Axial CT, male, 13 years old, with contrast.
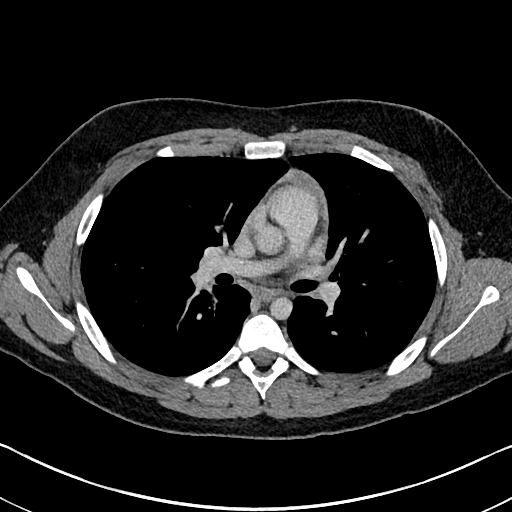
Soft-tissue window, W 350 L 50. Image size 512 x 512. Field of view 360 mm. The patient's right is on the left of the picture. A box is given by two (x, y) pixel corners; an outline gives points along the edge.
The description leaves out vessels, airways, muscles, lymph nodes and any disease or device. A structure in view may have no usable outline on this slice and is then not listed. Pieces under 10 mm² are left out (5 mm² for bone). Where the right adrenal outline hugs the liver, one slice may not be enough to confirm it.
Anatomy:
- Spinal canal: (253, 348)-(272, 365)
- Right lung: outline (201, 156) (271, 160) (273, 182) (247, 214) (232, 242) (228, 240) (224, 226) (234, 204) (232, 201) (221, 222) (213, 225) (221, 235) (221, 242) (208, 245) (203, 250) (197, 268) (189, 275) (193, 291) (186, 298) (175, 325) (177, 331) (192, 300) (204, 291) (210, 297) (207, 308) (215, 316) (218, 302) (214, 293) (214, 287) (218, 285) (216, 278) (220, 274) (228, 274) (232, 279) (230, 285) (241, 287) (249, 295) (249, 312) (235, 340) (210, 365) (192, 373) (168, 375) (130, 360) (105, 335) (86, 298) (82, 282) (82, 253) (102, 205) (121, 180) (155, 158)
- Left lung: outline (312, 154) (350, 156) (390, 174) (417, 203) (433, 252) (433, 296) (411, 338) (388, 361) (359, 371) (335, 371) (315, 365) (296, 348) (288, 333) (288, 321) (294, 301) (299, 296) (320, 300) (325, 305) (323, 315) (328, 318) (334, 314) (336, 301) (342, 292) (338, 282) (342, 271) (339, 270) (333, 280) (331, 274) (346, 255) (344, 247) (348, 237) (345, 235) (333, 254) (327, 256) (330, 209) (326, 192) (309, 171) (291, 160) (295, 156) with a hole (367, 225) (374, 233) (369, 234) (362, 244) (356, 246) (355, 244); (292, 280)-(314, 291)
- Heart: outline (284, 184) (309, 192) (319, 202) (327, 228) (323, 261) (305, 268) (288, 267) (271, 275) (239, 276) (229, 273) (226, 267) (228, 251) (249, 215)
- Thymus: outline (291, 168) (306, 173) (317, 182) (325, 197) (327, 220) (319, 199) (309, 190) (293, 183) (285, 182) (278, 185) (260, 203) (260, 201) (267, 191)
- Esophagus: outline (238, 280) (248, 281) (257, 286) (269, 288) (275, 292) (275, 297) (269, 303) (266, 303) (255, 297) (247, 288) (237, 282)
- Bones: outline (18, 268) (23, 268) (28, 272) (40, 293) (52, 309) (73, 325) (74, 328) (72, 330) (66, 327) (55, 316) (46, 303) (39, 296) (28, 290) (22, 284) (16, 271); outline (98, 196) (101, 196) (99, 210) (85, 239) (82, 242) (78, 243) (76, 238) (81, 219) (88, 206); outline (78, 304) (84, 307) (93, 318) (107, 344) (108, 349) (114, 360) (113, 361) (107, 359) (97, 349) (88, 337) (78, 315); (158, 147)-(172, 155); outline (259, 315) (267, 316) (276, 324) (287, 347) (292, 348) (316, 373) (310, 373) (304, 370) (284, 352) (280, 353) (265, 346) (260, 346) (245, 352) (240, 348) (240, 354) (236, 359) (214, 375) (208, 377) (201, 386) (186, 380) (190, 376) (221, 360) (232, 348) (238, 348) (245, 324); (213, 378)-(228, 385); outline (246, 356) (250, 359) (254, 366) (252, 373) (258, 377) (267, 377) (271, 374) (273, 372) (272, 366) (279, 357) (287, 362) (287, 367) (285, 370) (280, 373) (265, 390) (264, 397) (262, 397) (250, 377) (240, 367) (239, 363); (246, 142)-(283, 157); outline (355, 146) (365, 150) (384, 161) (391, 167) (391, 169) (390, 170) (378, 167) (364, 159) (353, 155) (352, 151); outline (422, 338) (425, 339) (424, 344) (415, 358) (402, 370) (394, 374) (389, 374) (388, 371) (393, 361) (413, 343); outline (430, 221) (432, 221) (437, 228) (443, 241) (446, 252) (447, 265) (445, 277) (442, 282) (440, 281) (438, 274) (434, 248) (430, 236); outline (488, 286) (493, 286) (498, 291) (498, 298) (495, 301) (487, 303) (478, 308) (463, 327) (432, 355) (431, 352) (436, 345) (454, 332) (475, 309) (480, 302) (485, 289)
- Skin surface: outline (165, 97) (197, 98) (241, 106) (287, 106) (357, 98) (410, 106) (442, 121) (511, 196) (511, 372) (435, 407) (368, 427) (301, 439) (246, 439) (182, 435) (132, 423) (100, 409) (57, 381) (1, 352) (1, 203) (68, 136) (98, 112) (123, 102)